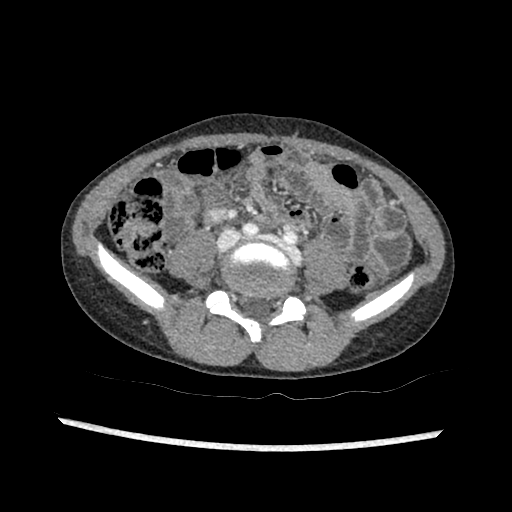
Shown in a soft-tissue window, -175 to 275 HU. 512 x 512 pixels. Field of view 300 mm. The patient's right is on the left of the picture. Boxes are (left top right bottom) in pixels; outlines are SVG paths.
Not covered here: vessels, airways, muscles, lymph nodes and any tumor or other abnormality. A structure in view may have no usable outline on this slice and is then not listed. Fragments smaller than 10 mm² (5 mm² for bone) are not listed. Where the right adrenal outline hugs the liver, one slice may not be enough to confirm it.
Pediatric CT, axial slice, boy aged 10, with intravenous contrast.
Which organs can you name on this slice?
Large bowel and small bowel.
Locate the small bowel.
Outline M265 144L298 149L324 164L346 163L360 176L376 179L387 200L405 215L403 231L411 242L407 261L388 276L380 278L368 264L349 260L326 238L323 230L326 216L279 182L270 169L262 182L265 194L278 196L287 209L305 210L311 228L294 222L262 228L257 220L262 210L245 178L246 162L217 177L233 204L224 220L207 225L200 209L192 227L175 238L167 236L164 230L165 188L157 175L160 170L171 166L179 155L198 148L233 146L246 154Z.
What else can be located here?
Large bowel: outline M142 176L157 178L163 187L162 228L167 241V260L164 267L156 272L144 271L133 266L115 244L108 225V212L114 199L128 191Z; (348 264 374 293)
Bone: outline M98 245H101L120 265L150 285L163 298V306L160 308H156L147 304L124 285L114 279L100 263L98 255Z; outline M215 291L225 292L228 296L230 307L234 311L243 318L257 322L260 328V338L258 341H252L246 329L236 321L225 315L212 313L210 311V309L206 306V300L207 297L212 292Z; (232 243 288 268); outline M289 297H296L304 305L306 310L305 313L302 315L303 318L301 320H290L279 324H271L270 322L282 312L283 303Z; outline M410 274L413 275L411 285L400 298L375 315L363 320H355L352 314L357 309L386 292Z
Body surface (skin): outline M234 113L303 118L335 128L389 161L432 201L451 237L453 277L439 317L413 345L373 365L322 377L264 379L213 375L126 345L102 329L81 308L66 281L60 248L64 219L76 196L105 169L144 144L201 120Z